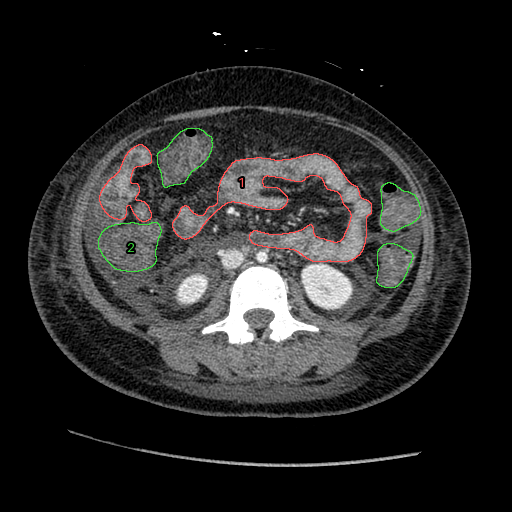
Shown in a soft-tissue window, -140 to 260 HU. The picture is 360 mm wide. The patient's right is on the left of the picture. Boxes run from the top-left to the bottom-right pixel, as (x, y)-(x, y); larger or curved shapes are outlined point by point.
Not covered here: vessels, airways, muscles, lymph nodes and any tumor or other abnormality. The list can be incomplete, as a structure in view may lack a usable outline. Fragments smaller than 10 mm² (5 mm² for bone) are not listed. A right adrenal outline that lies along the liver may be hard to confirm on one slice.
Axial CT image, 12 y, female, IV contrast given.
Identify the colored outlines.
1: small intestine
2: large intestine
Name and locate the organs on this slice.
- Large intestine: outline (130, 222) (139, 224) (157, 222) (160, 226) (161, 232) (155, 250) (156, 261) (146, 269) (138, 271) (116, 269) (105, 259) (98, 248) (98, 238) (105, 228) (114, 224); outline (186, 128) (199, 128) (211, 136) (211, 151) (207, 159) (190, 173) (184, 183) (164, 187) (156, 155) (165, 148) (180, 131); outline (386, 243) (397, 244) (410, 251) (413, 255) (403, 280) (395, 287) (384, 287) (376, 282) (378, 269) (377, 251) (383, 244); outline (387, 182) (393, 183) (402, 190) (414, 194) (419, 202) (421, 211) (419, 217) (415, 221) (395, 231) (385, 229) (380, 224) (380, 215) (382, 209) (380, 189) (381, 186)
- Small intestine: outline (138, 144) (142, 144) (149, 150) (151, 162) (135, 167) (132, 171) (130, 181) (138, 184) (139, 192) (135, 198) (144, 201) (148, 205) (151, 217) (146, 221) (139, 220) (128, 205) (124, 218) (113, 218) (102, 208) (99, 201) (100, 192) (107, 181) (119, 170) (127, 152); outline (313, 153) (332, 159) (346, 178) (357, 186) (360, 196) (371, 203) (371, 213) (366, 217) (365, 243) (355, 258) (348, 261) (312, 261) (293, 249) (257, 245) (249, 239) (253, 230) (281, 234) (311, 224) (316, 236) (339, 241) (348, 226) (350, 212) (340, 195) (327, 189) (316, 175) (302, 181) (265, 176) (262, 180) (264, 186) (277, 187) (287, 196) (286, 204) (280, 209) (232, 201) (218, 209) (192, 237) (181, 238) (173, 230) (172, 222) (182, 206) (186, 205) (194, 213) (202, 215) (217, 202) (220, 180) (235, 160) (256, 157) (281, 160)
- Right kidney: outline (195, 273) (201, 273) (206, 277) (206, 287) (201, 296) (195, 302) (189, 304) (181, 304) (177, 301) (176, 297) (178, 288) (187, 277)
- Duodenum: outline (237, 231) (241, 231) (245, 235) (245, 243) (237, 247) (226, 247) (222, 243) (224, 236)
- Left kidney: outline (313, 263) (328, 264) (341, 271) (349, 279) (351, 290) (345, 301) (339, 307) (322, 307) (312, 302) (308, 297) (302, 282) (302, 271) (306, 266)
- Skeleton: outline (252, 266) (269, 268) (276, 272) (287, 288) (286, 297) (291, 316) (295, 320) (316, 327) (317, 331) (296, 330) (289, 336) (276, 341) (270, 337) (272, 330) (269, 327) (274, 313) (267, 308) (259, 307) (249, 309) (243, 314) (248, 324) (247, 331) (253, 335) (251, 341) (232, 343) (223, 330) (203, 333) (204, 328) (223, 320) (229, 314) (233, 284) (242, 272)
- Outer skin contour: outline (226, 66) (284, 68) (325, 80) (352, 93) (399, 127) (427, 155) (455, 197) (465, 223) (471, 257) (471, 279) (463, 315) (450, 342) (431, 368) (412, 385) (384, 401) (350, 413) (313, 418) (210, 417) (176, 411) (124, 395) (93, 379) (60, 350) (40, 318) (28, 277) (28, 242) (40, 201) (56, 173) (85, 140) (143, 95) (188, 74)